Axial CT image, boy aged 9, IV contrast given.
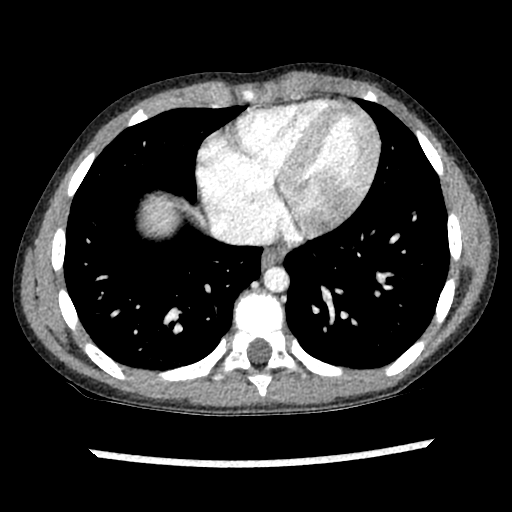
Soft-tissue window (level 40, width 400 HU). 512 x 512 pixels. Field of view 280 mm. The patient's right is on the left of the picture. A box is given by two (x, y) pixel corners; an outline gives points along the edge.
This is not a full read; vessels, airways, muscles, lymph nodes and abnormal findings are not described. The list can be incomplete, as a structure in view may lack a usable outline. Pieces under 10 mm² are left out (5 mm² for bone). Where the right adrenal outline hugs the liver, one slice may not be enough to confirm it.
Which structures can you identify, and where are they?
The spinal canal is at (247, 338)-(271, 364). Right lung at outline (234, 106) (241, 110) (208, 133) (195, 152) (194, 198) (162, 187) (143, 191) (130, 212) (131, 231) (147, 245) (172, 242) (189, 229) (227, 246) (259, 248) (259, 274) (235, 296) (227, 330) (200, 359) (190, 362) (174, 359) (167, 364) (160, 359) (153, 365) (118, 361) (86, 330) (66, 285) (66, 229) (74, 196) (95, 160) (127, 128) (179, 108) (217, 110) with a hole (101, 273) (107, 273) (110, 276) (106, 280) (94, 282) (95, 277) with a hole (206, 282) (212, 287) (210, 294) (203, 290) with a hole (173, 305) (184, 312) (181, 315) (184, 330) (176, 336) (170, 327) (161, 323) with a hole (117, 307) (122, 311) (110, 321) (108, 314). The left lung is at outline (361, 100) (382, 106) (415, 137) (439, 182) (449, 252) (445, 280) (425, 328) (394, 359) (372, 367) (331, 363) (311, 355) (292, 332) (286, 317) (292, 282) (284, 265) (286, 257) (307, 242) (333, 232) (348, 220) (368, 195) (376, 177) (382, 138) (378, 124) (359, 103) with a hole (413, 209) (418, 213) (414, 222) (409, 214) with a hole (395, 230) (402, 235) (389, 246) (387, 240) with a hole (377, 269) (389, 269) (396, 275) (388, 279) (394, 288) (390, 292) (383, 291) (379, 299) (371, 294) (378, 284) (373, 279) with a hole (322, 283) (330, 288) (341, 287) (345, 292) (342, 296) (332, 294) (336, 321) (328, 327) (327, 334) (321, 331) (327, 323) (327, 308) (319, 291) with a hole (310, 302) (320, 308) (318, 314) (311, 312) with a hole (341, 309) (346, 309) (358, 321) (358, 328) (339, 318). The heart is at outline (320, 98) (352, 102) (369, 116) (376, 128) (379, 138) (377, 163) (369, 187) (358, 205) (335, 227) (291, 246) (271, 242) (235, 244) (210, 235) (196, 176) (198, 151) (205, 138) (250, 110). Esophagus at (263, 247)-(281, 266). Liver at (137, 194)-(179, 236). Bones: (51, 229)-(64, 269); outline (62, 290) (67, 294) (75, 309) (77, 320) (73, 329) (66, 323) (59, 307) (58, 297) (60, 291); outline (91, 153) (93, 153) (94, 155) (87, 171) (75, 191) (71, 195) (69, 195) (68, 185) (72, 175) (83, 160); outline (87, 344) (91, 344) (96, 347) (111, 359) (120, 369) (124, 377) (122, 379) (114, 377) (96, 364) (85, 350); (129, 109)-(147, 125); outline (223, 339) (225, 340) (226, 344) (225, 351) (205, 375) (184, 380) (168, 380) (164, 379) (161, 376) (161, 374) (164, 372) (188, 366) (202, 360) (209, 355); outline (251, 294) (269, 295) (278, 302) (282, 316) (279, 329) (284, 337) (285, 351) (293, 360) (294, 368) (285, 365) (269, 367) (268, 362) (272, 354) (272, 347) (264, 338) (255, 337) (246, 348) (249, 367) (246, 369) (234, 367) (225, 370) (226, 358) (233, 350) (232, 342) (235, 335) (240, 331) (236, 323) (236, 308) (242, 298); (244, 91)-(252, 99); (249, 375)-(270, 395); outline (293, 340) (295, 340) (307, 354) (321, 362) (339, 368) (341, 373) (335, 376) (327, 376) (320, 375) (310, 370) (292, 352) (291, 347); (364, 91)-(375, 100); outline (419, 342) (423, 342) (423, 348) (419, 355) (400, 372) (393, 375) (388, 375) (386, 373) (387, 369) (408, 349); outline (419, 131) (426, 137) (440, 157) (442, 163) (442, 172) (440, 174) (432, 165) (420, 144) (417, 134) (417, 132); outline (451, 279) (454, 283) (453, 298) (447, 313) (444, 318) (439, 322) (437, 320) (436, 307) (442, 290) (446, 283); (448, 214)-(462, 259). Skin surface at outline (304, 62) (361, 68) (395, 84) (443, 127) (477, 174) (495, 217) (498, 259) (489, 299) (472, 329) (441, 360) (399, 393) (371, 403) (331, 411) (281, 415) (177, 413) (110, 401) (68, 381) (37, 353) (24, 334) (14, 308) (13, 276) (28, 221) (73, 143) (109, 105) (148, 84) (187, 74) (253, 72).